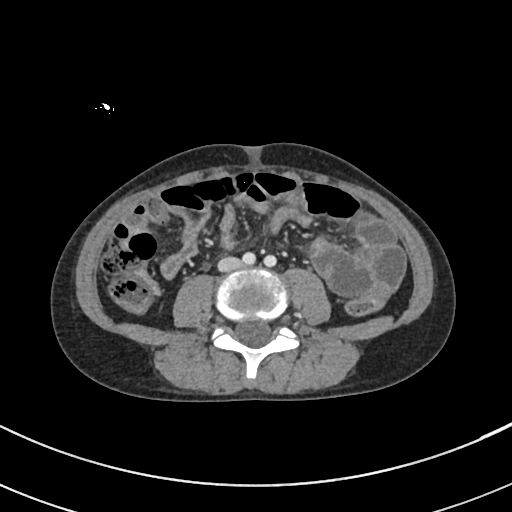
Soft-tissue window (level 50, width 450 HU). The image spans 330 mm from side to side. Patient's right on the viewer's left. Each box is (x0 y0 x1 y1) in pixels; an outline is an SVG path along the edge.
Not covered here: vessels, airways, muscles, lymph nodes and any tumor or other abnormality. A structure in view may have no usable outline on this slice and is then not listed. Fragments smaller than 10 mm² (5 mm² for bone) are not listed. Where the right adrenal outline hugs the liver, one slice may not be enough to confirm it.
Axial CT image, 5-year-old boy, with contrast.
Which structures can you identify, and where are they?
- Large intestine: outline M118 222L124 223L134 232L146 231L153 234L158 244L155 255L135 271L136 276L150 288L153 295L151 306L140 314L127 311L113 300L108 292V283L112 275L104 271L100 264L101 257L108 246L110 234Z; (344 289 389 315)
- Small intestine: outline M258 170L337 187L354 196L367 211L385 220L397 234V241L406 255L405 272L398 288L392 292L376 287L356 297L334 292L314 269L305 245L321 234L353 253L363 242L348 224L318 215L308 228L288 218L276 235L268 233L272 214L283 205L280 201L266 214L247 205H237L231 231L238 243L229 251L220 247L219 224L225 205L213 203L211 215L197 233V253L184 262L171 279L162 275L160 264L181 248L184 219L170 211L166 225L150 221L148 229L138 230L122 220V216L135 204L165 188Z; outline M144 265H147L146 268L149 276L158 283L161 291L160 295H155L150 285L138 276L137 270Z
- Bones: outline M283 328L290 330L294 334L297 345L291 349L269 353L260 361L253 377L247 376L246 360L241 353L234 350L223 349L216 346L214 343V332L217 329H221L224 333L228 334L241 344L249 348L258 349L272 341Z; outline M234 273H238L236 278V284L229 291L227 304L230 308L239 312L242 315L237 319H233L226 316L218 308V291L224 281L231 274Z; outline M281 291L285 293L286 303V306L282 312L275 317L263 318L258 316L257 313L259 311H270L276 305L277 300L275 292Z; (261 272 271 278)
- Skin surface: outline M279 142L311 146L352 164L405 203L434 234L449 263L455 290L453 322L437 354L417 372L393 385L353 395L296 401L149 399L116 391L83 373L68 358L56 337L50 294L60 256L84 219L129 180L180 152L212 144L259 146Z